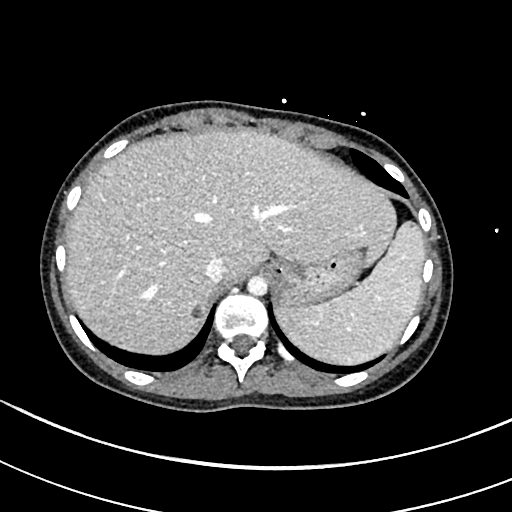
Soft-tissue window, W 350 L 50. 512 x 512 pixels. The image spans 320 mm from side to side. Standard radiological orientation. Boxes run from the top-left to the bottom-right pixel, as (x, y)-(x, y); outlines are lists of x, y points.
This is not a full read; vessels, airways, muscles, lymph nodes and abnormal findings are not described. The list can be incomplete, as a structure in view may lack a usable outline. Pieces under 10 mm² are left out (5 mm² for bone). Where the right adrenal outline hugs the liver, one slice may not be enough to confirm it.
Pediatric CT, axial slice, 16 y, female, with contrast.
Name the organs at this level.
Liver, right lung, vertebral canal, stomach, spleen and left lung.
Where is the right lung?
Outline (210, 316) (211, 324) (207, 336) (197, 354) (184, 365) (163, 371) (140, 369) (125, 365) (107, 355) (96, 345) (90, 336) (93, 335) (109, 346) (131, 354) (141, 354) (143, 356) (168, 356) (176, 352) (181, 352) (199, 334).
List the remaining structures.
- Liver: outline (222, 131) (257, 131) (279, 136) (375, 187) (388, 198) (396, 215) (395, 228) (387, 247) (367, 267) (366, 246) (308, 264) (292, 263) (270, 252) (261, 263) (219, 283) (211, 292) (190, 339) (168, 353) (131, 351) (104, 340) (90, 329) (74, 308) (65, 275) (68, 228) (85, 187) (101, 166) (130, 146) (152, 139)
- Vertebral canal: (231, 334)-(252, 353)
- Stomach: outline (353, 251) (361, 251) (363, 266) (354, 282) (342, 292) (321, 301) (300, 305) (281, 305) (276, 302) (274, 285) (264, 270) (266, 263) (270, 260) (277, 259) (294, 266) (305, 267)
- Spleen: outline (408, 220) (421, 229) (423, 271) (415, 309) (399, 340) (380, 355) (349, 365) (320, 361) (300, 350) (281, 329) (274, 313) (275, 307) (319, 304) (347, 292) (370, 275) (398, 229)
- Left lung: outline (276, 328) (294, 348) (296, 348) (302, 354) (317, 362) (327, 364) (330, 366) (365, 366) (357, 370) (345, 372) (323, 371) (312, 367) (300, 360) (289, 351) (278, 334); outline (352, 151) (360, 152) (374, 160) (394, 180) (396, 180) (403, 187) (405, 194) (403, 195) (397, 193) (373, 181) (354, 162) (352, 158)
- Bone: (56, 246)-(65, 270); (67, 186)-(81, 209); outline (70, 316) (73, 316) (77, 320) (93, 349) (87, 346) (76, 334) (70, 323); (104, 140)-(126, 158); (125, 371)-(153, 385); (215, 295)-(267, 340); outline (259, 341) (263, 342) (265, 348) (263, 354) (259, 359) (255, 360) (247, 368) (243, 376) (243, 379) (240, 381) (236, 369) (228, 361) (223, 359) (218, 354) (218, 349) (224, 343) (233, 351) (233, 354) (236, 357) (243, 359) (249, 355) (249, 351) (255, 347); (279, 345)-(292, 359); (335, 372)-(367, 386); (385, 164)-(404, 181); (401, 316)-(419, 343); (418, 209)-(431, 230); (423, 260)-(432, 281)
- Body surface (skin): outline (192, 100) (222, 100) (268, 109) (285, 108) (351, 124) (386, 142) (415, 173) (433, 199) (447, 234) (453, 263) (453, 290) (437, 346) (406, 383) (382, 397) (347, 407) (268, 409) (239, 406) (206, 413) (187, 413) (131, 401) (89, 379) (70, 360) (50, 323) (40, 281) (40, 248) (54, 199) (76, 163) (117, 124) (148, 108)